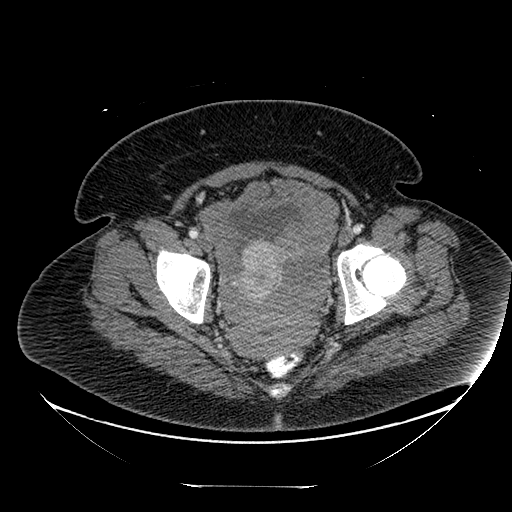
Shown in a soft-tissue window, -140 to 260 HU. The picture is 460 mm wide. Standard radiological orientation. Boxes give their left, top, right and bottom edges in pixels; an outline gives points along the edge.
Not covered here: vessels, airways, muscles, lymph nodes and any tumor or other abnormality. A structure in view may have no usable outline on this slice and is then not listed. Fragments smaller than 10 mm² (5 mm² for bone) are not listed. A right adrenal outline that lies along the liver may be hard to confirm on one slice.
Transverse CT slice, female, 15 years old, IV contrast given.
Structures:
Uterus and cervix: outline (251, 240) (267, 240) (276, 243) (285, 248) (290, 254) (289, 259) (282, 268) (279, 289) (271, 296) (255, 301) (244, 295) (237, 277) (242, 263) (242, 248)
Rectum: outline (297, 349) (303, 349) (304, 351) (300, 362) (292, 371) (279, 378) (273, 378) (268, 374) (264, 367) (265, 359)
Left femoral head: outline (381, 255) (389, 256) (396, 260) (401, 265) (405, 273) (405, 279) (402, 286) (397, 291) (388, 295) (378, 295) (372, 292) (366, 286) (363, 277) (364, 267) (366, 264) (371, 259)
Other bones: outline (163, 250) (180, 254) (186, 253) (208, 265) (210, 282) (201, 323) (193, 322) (177, 312) (161, 290) (156, 279) (156, 264) (157, 258); left=272, top=390, right=279, bottom=394; outline (359, 244) (377, 247) (383, 252) (371, 258) (365, 264) (362, 277) (365, 286) (372, 293) (382, 296) (387, 303) (378, 312) (353, 323) (346, 324) (344, 322) (346, 305) (338, 275) (337, 260) (342, 252) (350, 250)
Skin surface: outline (228, 100) (305, 100) (347, 110) (385, 128) (412, 151) (420, 164) (420, 179) (407, 185) (404, 191) (413, 198) (433, 202) (472, 222) (511, 257) (511, 287) (500, 332) (489, 361) (471, 385) (427, 397) (342, 429) (290, 437) (230, 436) (295, 434) (224, 433) (227, 437) (172, 427) (118, 409) (37, 365) (23, 353) (17, 336) (17, 321) (27, 290) (52, 260) (99, 225) (78, 220) (74, 211) (80, 185) (93, 164) (118, 140) (149, 122) (203, 104)